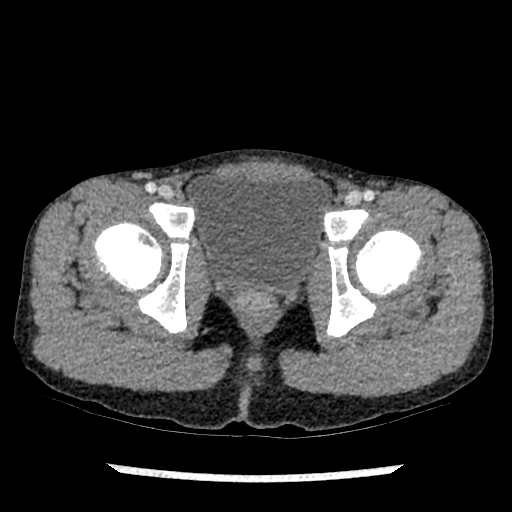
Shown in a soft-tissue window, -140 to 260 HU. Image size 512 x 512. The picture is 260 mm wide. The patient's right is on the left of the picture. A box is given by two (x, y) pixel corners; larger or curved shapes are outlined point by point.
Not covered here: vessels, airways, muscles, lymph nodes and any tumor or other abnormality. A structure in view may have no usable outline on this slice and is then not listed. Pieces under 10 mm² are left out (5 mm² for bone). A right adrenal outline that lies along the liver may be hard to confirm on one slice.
Pediatric CT, axial slice, male, 9 years old, with intravenous contrast.
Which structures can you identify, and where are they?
The right femoral head is at outline (117, 224) (130, 224) (142, 228) (159, 244) (159, 271) (155, 278) (144, 287) (129, 289) (99, 267) (95, 249) (96, 240) (104, 230). Urinary bladder: outline (205, 174) (309, 178) (320, 180) (329, 187) (331, 196) (313, 257) (294, 286) (282, 292) (271, 292) (251, 287) (224, 287) (214, 280) (188, 193) (190, 183). Rectum: (231, 289)-(277, 329). The left femoral head is at outline (385, 230) (400, 232) (408, 236) (417, 245) (420, 255) (417, 268) (409, 273) (405, 282) (387, 293) (378, 294) (369, 290) (360, 280) (356, 260) (358, 253) (367, 242) (379, 232). Other bones: outline (173, 243) (187, 244) (188, 246) (184, 280) (186, 326) (182, 331) (174, 333) (166, 329) (156, 319) (144, 313) (138, 304) (141, 298) (151, 293) (168, 276) (172, 263) (171, 245); (150, 203)-(194, 238); (324, 210)-(367, 241); outline (329, 247) (334, 249) (345, 247) (347, 249) (346, 268) (348, 279) (351, 285) (375, 306) (374, 312) (370, 317) (356, 324) (338, 337) (329, 335) (327, 332) (332, 305) (332, 272) (328, 252). Skin surface: outline (240, 149) (295, 152) (366, 172) (415, 180) (439, 190) (463, 207) (483, 230) (493, 273) (491, 348) (477, 376) (455, 393) (422, 407) (323, 431) (288, 427) (258, 429) (243, 425) (193, 429) (122, 415) (58, 393) (41, 381) (26, 365) (14, 330) (24, 249) (30, 228) (40, 212) (63, 192) (95, 176) (163, 166).